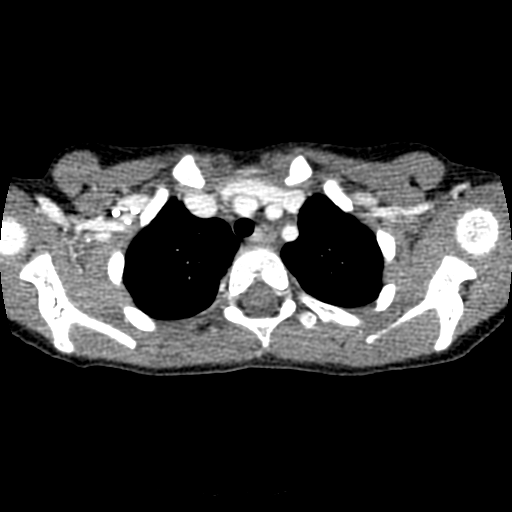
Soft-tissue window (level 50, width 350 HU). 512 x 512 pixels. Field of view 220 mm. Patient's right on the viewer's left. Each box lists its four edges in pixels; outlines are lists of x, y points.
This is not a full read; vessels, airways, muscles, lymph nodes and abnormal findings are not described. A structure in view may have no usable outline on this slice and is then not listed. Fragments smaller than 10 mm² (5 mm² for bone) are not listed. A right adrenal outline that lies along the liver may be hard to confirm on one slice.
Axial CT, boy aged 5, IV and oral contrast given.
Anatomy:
Right lung: outline (172, 200) (195, 218) (224, 222) (235, 237) (237, 247) (207, 306) (190, 315) (164, 318) (151, 315) (138, 305) (126, 285) (125, 267) (128, 251) (135, 239); 16.9 cm²
Spinal canal: outline (256, 283) (265, 284) (276, 295) (276, 306) (274, 311) (270, 315) (255, 317) (249, 314) (242, 304) (242, 297) (244, 292) (251, 285)
Esophagus: left=255, top=227, right=275, bottom=240
Left lung: outline (314, 196) (327, 199) (373, 237) (381, 268) (378, 291) (369, 301) (356, 305) (325, 301) (307, 291) (284, 261) (282, 251) (299, 237) (301, 210); 13.7 cm²
Bones: outline (8, 220) (11, 222) (15, 222) (23, 229) (25, 239) (23, 241) (23, 245) (16, 252) (6, 254) (1, 252) (1, 240) (3, 238) (3, 222); outline (46, 253) (51, 259) (68, 301) (88, 317) (130, 337) (135, 342) (132, 348) (101, 331) (77, 322) (70, 324) (67, 333) (73, 349) (64, 351) (55, 345) (52, 330) (39, 310) (39, 295) (36, 286) (20, 277) (21, 271) (27, 264); left=108, top=251, right=123, bottom=284; left=124, top=306, right=154, bottom=331; left=140, top=188, right=167, bottom=225; outline (188, 155) (192, 157) (193, 162) (199, 170) (200, 175) (204, 181) (203, 185) (200, 188) (196, 188) (181, 183) (173, 174) (174, 168) (185, 156); outline (287, 299) (290, 299) (294, 303) (295, 308) (288, 316) (281, 320) (271, 330) (269, 333) (269, 340) (266, 346) (263, 345) (262, 341) (255, 332) (244, 325) (229, 320) (224, 313) (224, 310) (230, 305) (232, 305) (237, 308) (242, 313) (243, 316) (249, 319) (276, 318) (280, 314) (280, 309); outline (257, 249) (267, 250) (279, 259) (286, 273) (287, 286) (282, 290) (273, 287) (262, 278) (261, 270) (256, 269) (253, 272) (256, 275) (253, 277) (249, 285) (238, 294) (230, 296) (230, 274) (234, 263) (244, 253); left=285, top=156, right=311, bottom=185; left=301, top=313, right=315, bottom=327; outline (304, 296) (316, 300) (318, 302) (339, 308) (354, 316) (359, 322) (356, 325) (344, 325) (332, 319) (324, 321) (315, 311) (302, 300); left=324, top=180, right=352, bottom=210; outline (445, 256) (461, 260) (471, 267) (476, 274) (474, 278) (465, 279) (458, 285) (457, 293) (462, 301) (463, 310) (455, 325) (450, 342) (442, 349) (434, 347) (440, 335) (441, 326) (440, 318) (434, 307) (401, 321) (398, 326) (380, 333) (372, 341) (368, 342) (368, 337) (379, 329) (396, 323) (408, 311) (425, 299) (430, 281); left=376, top=284, right=395, bottom=310; left=377, top=230, right=395, bottom=260; outline (479, 208) (490, 212) (496, 220) (497, 238) (493, 246) (488, 251) (475, 254) (469, 252) (462, 246) (458, 241) (456, 232) (458, 221) (467, 212)
Skin surface: outline (286, 141) (348, 145) (416, 142) (490, 173) (499, 183) (510, 206) (507, 211) (511, 232) (510, 304) (493, 331) (471, 350) (451, 361) (357, 376) (285, 369) (145, 375) (62, 361) (29, 345) (14, 331) (1, 305) (0, 228) (4, 210) (1, 206) (17, 182) (43, 170) (63, 150) (82, 143) (147, 146) (187, 142) (247, 148)